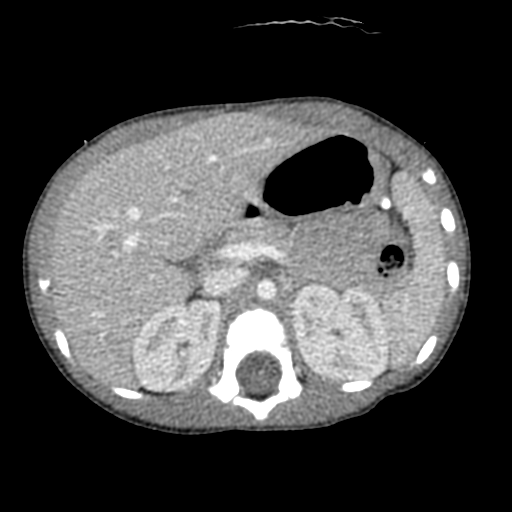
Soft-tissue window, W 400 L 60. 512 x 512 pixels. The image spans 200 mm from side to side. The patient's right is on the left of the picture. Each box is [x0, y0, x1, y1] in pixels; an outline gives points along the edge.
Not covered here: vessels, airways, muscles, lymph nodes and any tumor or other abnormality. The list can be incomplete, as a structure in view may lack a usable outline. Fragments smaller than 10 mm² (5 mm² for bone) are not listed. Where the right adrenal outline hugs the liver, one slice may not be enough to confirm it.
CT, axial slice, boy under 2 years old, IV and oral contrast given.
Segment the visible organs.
- Spinal canal: [237, 354, 280, 393]
- Liver: outline 229,112 243,112 335,133 290,153 255,177 234,200 219,237 211,245 174,262 175,267 187,272 191,287 182,296 162,301 139,323 128,351 129,372 136,387 103,383 88,373 76,357 54,298 52,248 64,202 77,182 106,155 141,140
- Gallbladder: [176, 256, 197, 271]
- Spleen: outline 400,171 420,184 435,217 444,252 445,293 416,353 407,362 392,367 392,342 384,305 412,281 416,257 412,232 404,215 394,204 391,193 392,178
- Stomach: outline 338,133 368,144 385,160 385,174 371,202 364,207 294,221 273,216 258,197 262,175 296,152
- Pancreas: outline 257,222 274,222 285,226 289,230 291,254 283,251 271,243 260,238 238,238 238,230 241,227 247,224
- Duodenum: outline 247,192 251,192 255,196 261,208 266,214 267,218 262,220 247,221 239,224 234,228 230,224 232,214 241,197
- Small intestine: outline 367,208 387,214 389,219 389,230 374,242 369,252 369,275 380,284 400,288 379,301 363,287 347,285 339,290 332,284 292,273 288,269 294,256 293,232 300,223
- Large intestine: [372, 233, 409, 283]; [378, 194, 391, 210]
- Left adrenal gland: [278, 274, 293, 292]
- Right kidney: outline 194,300 215,300 220,307 216,342 209,366 198,378 182,387 169,391 147,388 140,382 132,358 132,348 140,329 162,309 187,307
- Left kidney: outline 313,283 327,286 340,295 347,289 362,291 377,302 388,342 387,365 380,375 363,380 331,380 315,372 305,362 298,347 292,306 297,294
- Bones: [55, 330, 69, 357]; [113, 388, 141, 398]; outline 257,308 271,312 283,327 285,342 282,346 290,352 295,379 301,386 296,397 277,403 263,419 257,419 249,410 234,404 231,400 223,402 209,390 222,376 224,349 228,347 226,337 230,324 245,311 with a hole 256,349 269,351 274,355 279,360 282,370 279,392 263,402 237,395 239,387 235,369 247,353; [342, 380, 371, 391]; [415, 336, 436, 363]; [423, 169, 435, 183]; [441, 208, 455, 232]; [447, 262, 459, 290]
- Skin surface: outline 290,96 329,97 374,112 422,144 447,174 463,211 470,244 468,299 449,348 436,367 415,386 360,415 323,427 176,434 142,427 109,413 76,389 60,372 42,345 30,318 23,287 22,252 28,222 42,190 59,166 80,146 129,118 186,105